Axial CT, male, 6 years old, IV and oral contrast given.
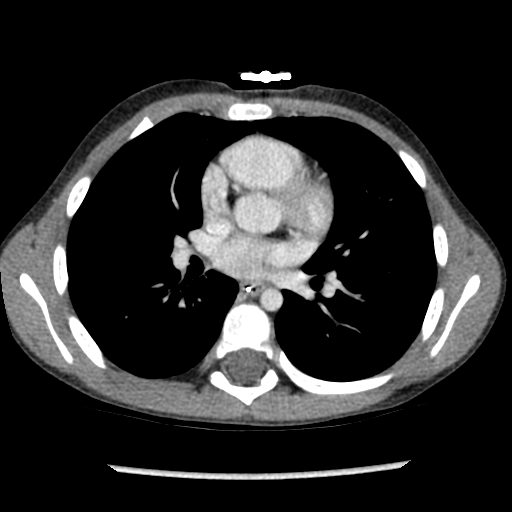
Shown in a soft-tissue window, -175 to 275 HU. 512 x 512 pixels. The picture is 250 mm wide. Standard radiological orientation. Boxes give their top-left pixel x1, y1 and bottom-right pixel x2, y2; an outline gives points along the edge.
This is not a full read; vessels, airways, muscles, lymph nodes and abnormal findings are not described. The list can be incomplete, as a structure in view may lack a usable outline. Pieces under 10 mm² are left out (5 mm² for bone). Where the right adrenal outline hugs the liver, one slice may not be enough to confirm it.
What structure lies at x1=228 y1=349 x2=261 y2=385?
Spinal canal.
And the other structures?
Right lung: outline [178, 114, 239, 122, 241, 136, 217, 150, 203, 168, 199, 180, 201, 224, 183, 235, 175, 233, 171, 238, 169, 258, 179, 278, 165, 290, 161, 304, 170, 298, 186, 277, 192, 257, 201, 261, 203, 268, 199, 278, 207, 279, 208, 272, 217, 272, 234, 280, 237, 292, 223, 316, 215, 340, 197, 362, 179, 373, 147, 377, 115, 363, 82, 322, 70, 296, 68, 236, 72, 221, 92, 183, 114, 155, 135, 138] with a hole [179, 163, 182, 166, 174, 190, 182, 209, 177, 214, 169, 198, 169, 182] with a hole [177, 289, 186, 298, 186, 310, 176, 307]; 69.7 cm²
Heart: outline [253, 134, 280, 140, 313, 159, 327, 175, 333, 197, 329, 227, 311, 256, 288, 274, 259, 279, 234, 275, 209, 252, 204, 236, 201, 195, 204, 172, 214, 156, 236, 140]; 36.2 cm²
Esophagus: x1=239 y1=280 x2=260 y2=300
Left lung: outline [275, 118, 334, 118, 360, 126, 391, 149, 423, 196, 435, 257, 433, 289, 421, 325, 405, 350, 385, 368, 366, 377, 335, 381, 311, 375, 291, 361, 276, 336, 276, 317, 284, 304, 284, 291, 314, 302, 332, 322, 334, 333, 341, 326, 361, 336, 359, 328, 337, 319, 320, 298, 329, 300, 339, 291, 361, 304, 369, 300, 360, 291, 348, 288, 335, 267, 322, 273, 304, 270, 304, 265, 328, 238, 336, 214, 336, 195, 329, 172, 313, 155, 258, 128, 259, 120] with a hole [368, 228, 370, 232, 359, 242, 356, 238] with a hole [339, 241, 344, 241, 344, 246, 352, 250, 346, 258, 338, 258, 341, 252, 333, 250]; x1=311 y1=276 x2=322 y2=289; 63.7 cm²
Bones: outline [23, 273, 27, 274, 30, 277, 46, 303, 50, 323, 57, 336, 72, 357, 71, 362, 68, 362, 62, 355, 50, 332, 41, 307, 21, 286, 19, 279]; x1=53 y1=247 x2=67 y2=293; outline [83, 178, 87, 178, 89, 180, 87, 190, 78, 207, 70, 215, 67, 212, 67, 200, 69, 194, 72, 188]; outline [71, 318, 75, 318, 83, 326, 96, 344, 103, 363, 102, 367, 96, 365, 86, 355, 75, 340, 69, 324]; x1=131 y1=117 x2=152 y2=137; outline [270, 370, 272, 370, 277, 377, 277, 381, 274, 386, 255, 397, 249, 404, 246, 404, 237, 397, 214, 385, 211, 381, 211, 375, 214, 372, 219, 372, 231, 385, 245, 388, 257, 387, 261, 384, 262, 378]; x1=216 y1=304 x2=272 y2=358; x1=228 y1=103 x2=267 y2=119; outline [281, 352, 295, 369, 306, 376, 318, 380, 327, 382, 353, 382, 383, 376, 389, 377, 382, 384, 376, 387, 358, 392, 347, 394, 318, 394, 308, 391, 292, 380, 280, 365, 279, 357]; x1=400 y1=152 x2=425 y2=185; outline [438, 290, 441, 290, 443, 293, 442, 309, 433, 331, 427, 338, 424, 338, 424, 319, 430, 301, 433, 295]; outline [473, 275, 477, 275, 479, 278, 478, 288, 458, 312, 442, 346, 436, 354, 432, 355, 432, 348, 437, 343, 443, 333, 447, 321, 459, 301, 465, 285]; x1=434 y1=226 x2=448 y2=264
Skin surface: outline [176, 79, 211, 80, 242, 91, 294, 89, 304, 85, 340, 88, 375, 100, 402, 120, 419, 138, 455, 193, 486, 231, 507, 271, 508, 285, 502, 305, 473, 354, 444, 379, 405, 403, 382, 411, 289, 429, 190, 422, 124, 409, 74, 389, 37, 365, 17, 342, 1, 303, 1, 237, 41, 196, 81, 140, 108, 111, 144, 88]